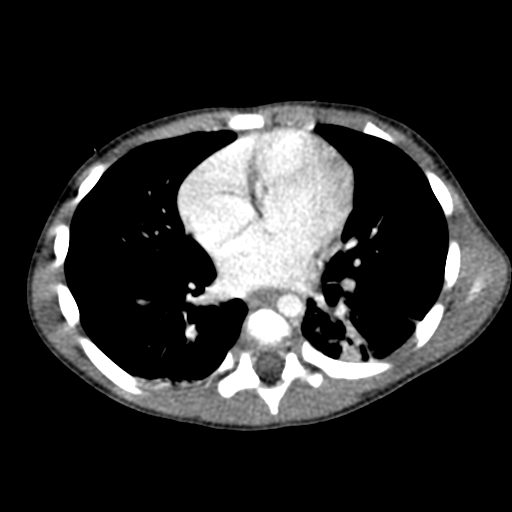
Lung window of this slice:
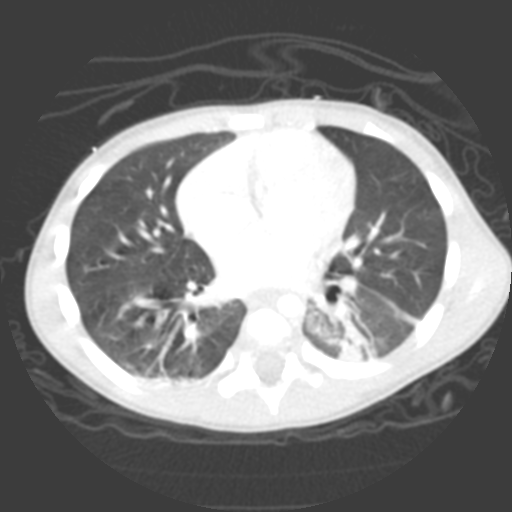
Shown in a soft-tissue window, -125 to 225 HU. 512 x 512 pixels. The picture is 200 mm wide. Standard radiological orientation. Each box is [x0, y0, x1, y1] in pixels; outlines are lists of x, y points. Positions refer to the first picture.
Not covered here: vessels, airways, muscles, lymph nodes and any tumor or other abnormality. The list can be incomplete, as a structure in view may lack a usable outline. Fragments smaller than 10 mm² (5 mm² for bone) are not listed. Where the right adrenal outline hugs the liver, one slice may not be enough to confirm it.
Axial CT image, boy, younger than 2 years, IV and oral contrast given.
Outlined structures:
| Label | Position |
|---|---|
| Right lung | outline 223,131 231,132 234,137 194,165 181,180 175,194 175,208 183,234 203,250 215,272 215,276 198,293 193,281 187,283 188,290 178,313 183,320 184,344 194,345 200,332 188,319 189,307 195,310 211,306 219,308 240,300 246,311 239,332 219,364 203,377 175,379 165,374 148,377 131,373 109,357 82,324 80,309 66,278 72,220 80,203 108,169 133,150 197,132 with a hole 138,296 152,299 154,304 151,307 138,306 133,302 |
| Heart | outline 277,126 317,136 331,146 351,169 351,209 341,225 341,245 323,262 319,286 315,289 267,287 242,297 219,299 215,293 205,289 215,281 218,270 193,233 185,230 178,206 179,189 188,175 210,156 246,134 271,131 |
| Vertebral canal | outline 264,350 275,350 283,358 284,367 279,375 272,378 263,378 256,372 256,358 |
| Esophagus | [258, 291, 278, 307] |
| Left lung | outline 315,308 326,315 328,320 332,324 339,324 342,327 342,335 334,340 340,348 340,351 336,357 332,357 314,346 302,330 302,324 306,313 309,310; outline 321,124 342,126 374,136 401,150 423,173 445,219 447,252 439,293 425,314 415,321 408,337 381,357 375,354 351,321 346,297 342,294 331,305 324,296 322,277 329,262 339,252 352,249 358,240 355,237 342,239 354,206 354,170 346,158 317,132 with a hole 346,276 356,282 352,293 345,294 337,283 |
| Bone | [54, 225, 68, 265]; [57, 285, 78, 325]; [75, 166, 103, 201]; outline 82,339 85,339 92,343 113,363 133,378 135,381 135,387 140,392 129,392 120,387 104,374 87,355 80,341; outline 243,353 249,355 252,369 258,377 258,386 260,388 275,388 284,382 282,373 285,367 286,356 290,353 295,355 307,376 319,374 322,380 319,385 314,386 304,377 294,377 279,399 276,413 271,412 269,406 256,387 239,389 230,396 225,397 220,393 218,385 237,369; [219, 353, 232, 371]; [230, 114, 263, 129]; outline 261,309 271,310 282,317 288,326 288,333 286,335 283,335 279,340 267,343 262,342 251,334 248,328 249,318 252,314; outline 305,342 316,351 333,360 354,363 368,363 372,361 375,363 387,364 388,367 378,373 365,377 352,379 332,377 320,367 304,358 302,354 302,346; [364, 123, 391, 140]; [416, 305, 443, 346]; [428, 173, 452, 213]; [445, 243, 460, 286] |
| Body surface (skin) | outline 287,100 316,100 366,108 397,121 421,137 442,159 490,231 510,252 510,298 484,331 450,359 360,409 318,423 266,430 217,429 149,415 95,389 51,352 37,333 28,310 27,278 32,256 45,223 65,188 79,169 101,149 149,122 191,110 |